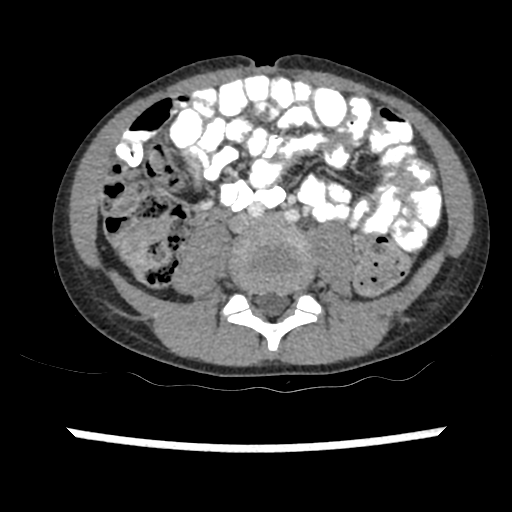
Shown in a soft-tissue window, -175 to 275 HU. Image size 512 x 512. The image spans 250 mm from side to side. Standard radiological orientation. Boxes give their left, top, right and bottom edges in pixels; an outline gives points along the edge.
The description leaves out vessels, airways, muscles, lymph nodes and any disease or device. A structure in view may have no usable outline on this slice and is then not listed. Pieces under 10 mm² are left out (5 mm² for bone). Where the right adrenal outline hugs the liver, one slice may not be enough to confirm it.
Axial CT, 8-year-old boy, IV contrast given.
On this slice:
Large intestine: outline (114, 159) (126, 165) (124, 178) (127, 181) (143, 179) (150, 182) (190, 214) (191, 232) (179, 271) (167, 287) (143, 284) (108, 243) (100, 192) (106, 169); outline (385, 234) (398, 247) (413, 256) (413, 266) (399, 283) (385, 293) (377, 296) (363, 295) (353, 285) (356, 256) (370, 237)
Small intestine: outline (254, 75) (296, 80) (364, 97) (376, 105) (392, 108) (410, 123) (415, 149) (434, 164) (442, 195) (437, 227) (422, 251) (416, 254) (401, 247) (389, 233) (361, 234) (342, 220) (317, 221) (312, 216) (312, 208) (297, 199) (296, 187) (310, 171) (344, 185) (354, 198) (370, 193) (380, 179) (381, 169) (376, 155) (366, 144) (359, 145) (352, 152) (343, 171) (328, 167) (320, 154) (304, 157) (281, 181) (286, 197) (280, 204) (268, 208) (256, 200) (224, 221) (199, 228) (194, 226) (194, 216) (210, 210) (220, 201) (220, 185) (246, 180) (249, 176) (254, 157) (235, 141) (224, 138) (218, 144) (217, 151) (230, 146) (239, 156) (222, 169) (217, 180) (206, 182) (202, 191) (174, 193) (146, 177) (126, 177) (128, 164) (116, 157) (114, 150) (124, 130) (147, 106) (174, 94)
Bones: outline (237, 294) (245, 298) (249, 306) (248, 308) (253, 315) (270, 324) (282, 322) (292, 315) (297, 308) (296, 305) (299, 298) (304, 295) (310, 296) (319, 305) (321, 310) (314, 315) (316, 317) (315, 321) (296, 326) (287, 331) (280, 338) (277, 348) (275, 350) (270, 350) (268, 348) (267, 339) (260, 332) (245, 325) (229, 322) (227, 320) (228, 317) (224, 314) (223, 309) (230, 299)
Skin surface: outline (292, 55) (337, 62) (395, 86) (434, 114) (461, 145) (479, 179) (489, 225) (485, 270) (471, 301) (452, 323) (421, 345) (371, 365) (330, 375) (233, 378) (205, 375) (151, 359) (103, 335) (81, 315) (66, 293) (53, 250) (52, 223) (58, 190) (83, 140) (122, 100) (178, 68) (221, 56) (271, 62)